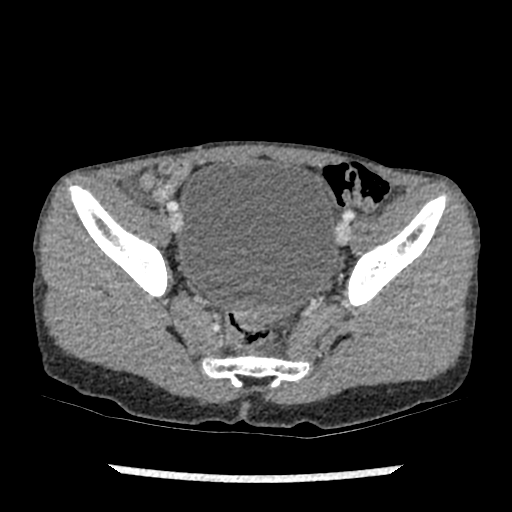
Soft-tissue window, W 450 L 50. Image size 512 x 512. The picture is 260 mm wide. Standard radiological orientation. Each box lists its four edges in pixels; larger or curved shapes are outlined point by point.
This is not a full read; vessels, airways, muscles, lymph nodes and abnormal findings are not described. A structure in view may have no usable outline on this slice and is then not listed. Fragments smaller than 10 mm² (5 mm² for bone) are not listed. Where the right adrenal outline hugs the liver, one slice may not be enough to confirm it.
CT, axial slice, 9-year-old male, with intravenous contrast.
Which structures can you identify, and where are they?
Large intestine at left=123, top=176, right=138, bottom=192; outline (343, 160) (362, 162) (384, 176) (390, 183) (390, 192) (372, 211) (368, 213) (354, 206) (338, 209) (334, 205) (319, 170) (325, 164). Small intestine at outline (178, 158) (189, 159) (192, 163) (183, 182) (167, 199) (163, 201) (154, 199) (152, 197) (152, 192) (146, 191) (142, 187) (140, 183) (140, 178) (146, 172) (150, 171) (155, 177) (154, 185) (156, 187) (163, 185) (171, 175) (169, 173) (160, 173) (158, 171) (158, 165) (164, 160). Urinary bladder at outline (242, 160) (277, 162) (310, 172) (323, 185) (331, 212) (337, 249) (331, 275) (302, 302) (278, 313) (248, 314) (215, 303) (190, 280) (181, 262) (180, 237) (185, 222) (181, 197) (186, 183) (203, 168). Rectum at left=225, top=312, right=282, bottom=351. Bones at outline (76, 185) (87, 190) (124, 230) (158, 250) (168, 276) (166, 288) (160, 296) (152, 296) (147, 292) (94, 241) (71, 199) (69, 188); outline (247, 356) (274, 358) (291, 362) (306, 362) (309, 365) (309, 368) (299, 379) (291, 381) (281, 380) (279, 384) (274, 387) (271, 384) (278, 377) (275, 374) (257, 376) (235, 373) (233, 375) (241, 383) (239, 387) (236, 387) (231, 382) (230, 378) (211, 377) (203, 368) (203, 362) (206, 359) (225, 359) with a hole (221, 364) (226, 366) (235, 364) (238, 368) (233, 371) (217, 372) (213, 367) with a hole (280, 365) (284, 368) (296, 367) (299, 371) (293, 375) (276, 372) (273, 368); outline (442, 195) (445, 196) (444, 209) (422, 252) (370, 300) (356, 306) (350, 303) (347, 293) (348, 283) (358, 260) (365, 253) (393, 239) (428, 202). Skin surface: outline (225, 140) (276, 141) (324, 147) (377, 166) (439, 174) (461, 190) (473, 208) (479, 227) (478, 294) (471, 362) (463, 381) (452, 393) (387, 417) (335, 429) (305, 425) (286, 428) (222, 423) (187, 425) (137, 417) (108, 401) (84, 395) (48, 373) (36, 338) (32, 289) (35, 229) (44, 201) (54, 184) (68, 172) (81, 167).